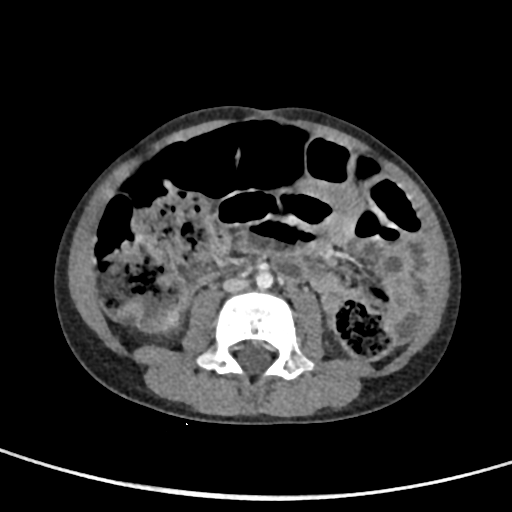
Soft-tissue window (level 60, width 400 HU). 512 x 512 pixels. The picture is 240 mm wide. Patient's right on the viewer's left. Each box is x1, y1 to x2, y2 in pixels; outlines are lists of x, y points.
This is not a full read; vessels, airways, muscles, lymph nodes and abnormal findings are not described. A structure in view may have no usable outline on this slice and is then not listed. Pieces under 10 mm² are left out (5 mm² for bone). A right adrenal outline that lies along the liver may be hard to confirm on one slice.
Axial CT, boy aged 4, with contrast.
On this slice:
[{"structure": "large intestine", "location": ["outline [249, 118, 267, 118, 282, 125, 294, 124, 310, 133, 303, 144, 304, 170, 301, 177, 279, 189, 240, 191, 211, 206, 210, 215, 228, 233, 231, 247, 218, 259, 198, 264, 173, 264, 187, 282, 190, 301, 186, 307, 169, 307, 163, 314, 160, 331, 147, 333, 136, 326, 112, 320, 98, 304, 90, 277, 92, 239, 108, 198, 119, 191, 119, 184, 129, 174, 163, 146, 221, 124]", "outline [343, 297, 356, 298, 385, 315, 395, 338, 395, 345, 387, 355, 373, 361, 361, 361, 353, 357, 339, 342, 333, 330, 332, 312, 335, 302]"]},
{"structure": "right kidney", "location": ["x1=163 y1=307 x2=182 y2=328"]},
{"structure": "small intestine", "location": ["x1=185 y1=267 x2=201 y2=278", "outline [315, 135, 338, 140, 353, 151, 378, 159, 383, 169, 405, 189, 424, 223, 432, 254, 430, 293, 421, 327, 406, 343, 398, 344, 383, 310, 354, 295, 341, 295, 334, 300, 330, 311, 331, 326, 328, 327, 320, 298, 308, 283, 279, 275, 264, 255, 237, 250, 235, 244, 240, 231, 227, 228, 217, 220, 217, 205, 226, 198, 249, 191, 283, 190, 298, 182, 306, 172, 306, 145]"]},
{"structure": "skeleton", "location": ["outline [247, 293, 268, 294, 281, 299, 287, 305, 291, 312, 297, 347, 313, 364, 310, 369, 304, 369, 291, 379, 266, 374, 279, 357, 279, 350, 264, 339, 252, 338, 242, 339, 227, 348, 241, 373, 218, 373, 214, 368, 207, 369, 198, 363, 201, 356, 213, 355, 217, 351, 216, 328, 226, 302, 234, 296]"]},
{"structure": "outer skin contour", "location": ["outline [213, 107, 238, 107, 262, 112, 305, 108, 337, 117, 364, 130, 396, 153, 436, 198, 449, 222, 459, 253, 459, 310, 453, 333, 440, 360, 430, 374, 401, 399, 364, 415, 328, 423, 205, 423, 175, 417, 114, 393, 98, 382, 72, 352, 56, 310, 54, 269, 62, 233, 76, 204, 102, 170, 139, 140, 174, 118]"]}]